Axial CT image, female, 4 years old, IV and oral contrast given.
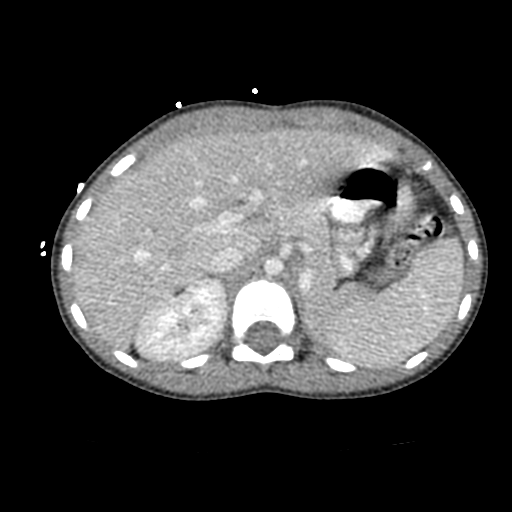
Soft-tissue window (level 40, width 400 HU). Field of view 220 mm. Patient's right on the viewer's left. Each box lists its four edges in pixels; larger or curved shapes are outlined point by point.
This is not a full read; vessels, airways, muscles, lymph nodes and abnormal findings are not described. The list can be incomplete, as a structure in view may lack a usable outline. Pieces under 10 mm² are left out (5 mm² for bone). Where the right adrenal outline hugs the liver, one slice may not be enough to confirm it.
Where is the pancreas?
Outline (317, 215) (325, 218) (329, 229) (328, 258) (335, 278) (332, 291) (335, 293) (347, 283) (359, 283) (374, 294) (372, 298) (351, 303) (336, 316) (330, 327) (328, 347) (315, 338) (305, 320) (303, 301) (310, 290) (311, 276) (304, 261) (312, 251) (297, 234) (297, 227) (303, 220).
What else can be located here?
Spinal canal: left=244, top=322, right=280, bottom=352
Liver: outline (284, 128) (325, 130) (369, 138) (386, 145) (395, 155) (391, 159) (358, 163) (342, 170) (329, 182) (325, 202) (319, 209) (239, 265) (223, 273) (200, 277) (147, 306) (133, 325) (129, 350) (105, 341) (82, 310) (74, 280) (76, 243) (97, 204) (135, 165) (167, 144) (214, 132) (261, 132)
Spleen: outline (441, 239) (458, 240) (463, 253) (461, 292) (443, 329) (424, 347) (391, 366) (364, 365) (337, 354) (325, 335) (330, 320) (349, 304) (381, 295) (408, 274) (414, 258) (423, 247)
Stomach: outline (363, 165) (381, 165) (399, 170) (415, 191) (415, 211) (397, 235) (388, 235) (372, 224) (340, 225) (328, 217) (327, 201) (334, 181) (348, 170)
Small intestine: left=332, top=226, right=373, bottom=278
Large intestine: outline (434, 206) (440, 211) (446, 221) (444, 234) (421, 245) (413, 253) (407, 269) (399, 278) (382, 286) (372, 285) (368, 278) (370, 272) (385, 262) (395, 240)
Right kidney: outline (207, 278) (219, 280) (226, 294) (226, 318) (219, 339) (207, 349) (176, 361) (162, 363) (145, 358) (134, 340) (143, 315) (151, 307) (182, 294) (194, 283)
Bones: left=61, top=244, right=72, bottom=270; left=71, top=304, right=86, bottom=328; left=76, top=198, right=91, bottom=220; left=111, top=155, right=134, bottom=176; left=114, top=351, right=136, bottom=367; left=181, top=354, right=208, bottom=367; left=232, top=280, right=294, bottom=338; outline (240, 343) (246, 345) (261, 356) (266, 356) (279, 345) (284, 344) (291, 348) (293, 356) (288, 360) (274, 360) (265, 363) (251, 360) (237, 360) (233, 357) (232, 353) (234, 348); left=326, top=358, right=354, bottom=371; left=406, top=352, right=427, bottom=368; left=423, top=162, right=430, bottom=169; left=450, top=195, right=463, bottom=213; left=458, top=294, right=471, bottom=319; left=468, top=240, right=477, bottom=259
Skin surface: outline (314, 99) (352, 102) (394, 120) (438, 156) (471, 201) (485, 237) (487, 277) (477, 314) (454, 351) (437, 368) (409, 385) (387, 393) (347, 399) (314, 399) (274, 393) (214, 400) (177, 399) (136, 387) (99, 366) (75, 341) (60, 315) (50, 267) (56, 230) (84, 180) (131, 136) (179, 106) (210, 100) (287, 103)